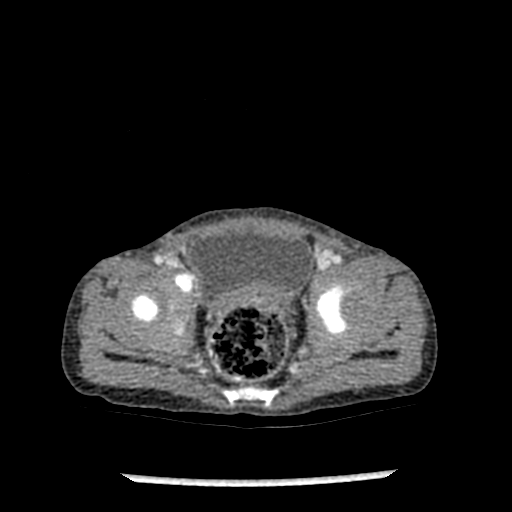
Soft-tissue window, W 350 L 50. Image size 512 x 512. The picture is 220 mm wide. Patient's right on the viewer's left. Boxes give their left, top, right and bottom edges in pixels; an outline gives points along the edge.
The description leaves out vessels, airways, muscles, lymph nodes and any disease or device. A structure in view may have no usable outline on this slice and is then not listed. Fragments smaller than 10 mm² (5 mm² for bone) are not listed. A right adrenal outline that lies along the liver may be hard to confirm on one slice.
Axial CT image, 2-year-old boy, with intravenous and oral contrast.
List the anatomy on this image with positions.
[{"structure": "head of the right femur", "location": ["left=131, top=295, right=158, bottom=321"]},
{"structure": "bladder", "location": ["outline (241, 228) (293, 234) (308, 244) (312, 268) (297, 294) (254, 289) (235, 293) (211, 305) (202, 305) (197, 277) (185, 258) (188, 245) (203, 234)"]},
{"structure": "rectum", "location": ["outline (242, 300) (275, 306) (283, 312) (287, 321) (287, 356) (279, 371) (264, 381) (246, 383) (227, 379) (215, 371) (208, 356) (206, 338) (212, 320) (226, 306)"]},
{"structure": "large bowel", "location": ["left=247, top=292, right=290, bottom=313"]},
{"structure": "remaining bones", "location": ["left=175, top=275, right=191, bottom=291", "left=224, top=388, right=277, bottom=405", "left=317, top=288, right=345, bottom=332"]},
{"structure": "body surface (skin)", "location": ["outline (248, 206) (269, 206) (302, 214) (370, 244) (407, 266) (419, 279) (429, 299) (437, 330) (435, 365) (425, 385) (417, 392) (397, 399) (297, 417) (260, 419) (126, 407) (87, 395) (70, 382) (62, 365) (64, 318) (76, 285) (95, 264) (145, 244) (203, 212)"]}]